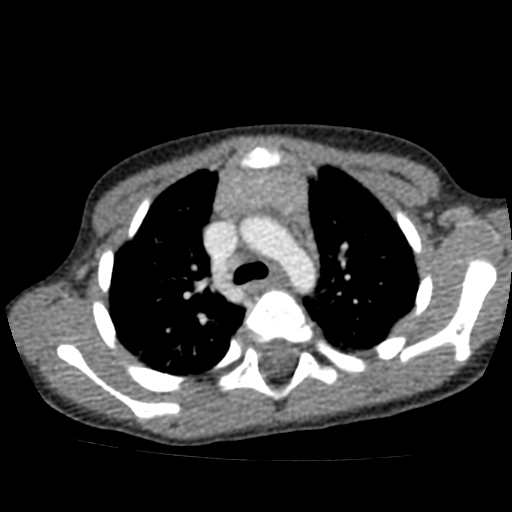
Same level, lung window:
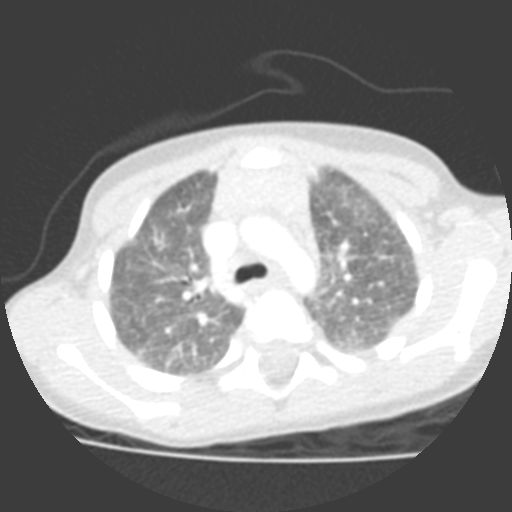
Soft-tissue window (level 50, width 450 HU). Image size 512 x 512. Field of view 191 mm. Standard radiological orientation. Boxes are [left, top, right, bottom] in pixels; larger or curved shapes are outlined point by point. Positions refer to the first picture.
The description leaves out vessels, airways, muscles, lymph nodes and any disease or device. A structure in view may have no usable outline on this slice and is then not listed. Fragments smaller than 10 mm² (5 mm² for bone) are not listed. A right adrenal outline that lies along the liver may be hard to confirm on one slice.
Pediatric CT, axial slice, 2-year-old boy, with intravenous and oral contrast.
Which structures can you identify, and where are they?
The right lung is at outline 200,171 214,176 211,208 199,229 207,266 202,276 191,280 181,293 181,299 195,301 208,292 239,308 243,314 241,322 229,335 223,355 215,363 200,371 175,373 171,366 183,355 180,342 171,349 162,368 147,360 141,349 134,352 122,342 112,317 112,275 116,255 135,240 156,200 176,183 with a hole 198,310 204,311 214,321 200,326 194,316. The thymus is at outline 274,168 296,170 305,186 307,218 317,259 308,248 301,224 290,215 261,205 252,206 223,218 214,215 218,182 226,170. Esophagus at [250, 272, 287, 295]. The spinal canal is at [259, 340, 296, 378]. Left lung: outline 325,168 348,176 379,204 402,234 415,268 417,288 412,305 389,324 380,340 368,345 349,338 331,341 307,305 326,290 322,285 322,254 310,212 312,186 320,180 with a hole 345,239 350,244 347,270 352,278 348,282 341,277 335,260 338,247. Bones at outline 62,344 72,345 80,353 86,365 95,375 107,386 122,395 139,402 174,403 179,407 179,410 176,413 164,413 161,415 157,414 147,418 139,417 127,404 98,384 79,368 62,359 57,353 58,347; [93, 302, 114, 347]; [98, 251, 113, 291]; [128, 366, 182, 391]; [129, 200, 148, 236]; [217, 340, 240, 367]; outline 249,348 257,354 257,368 264,383 276,394 281,394 291,383 299,364 300,357 305,352 313,358 321,369 330,368 334,370 336,377 331,383 327,383 308,375 285,394 277,397 252,387 224,389 220,384 221,379 244,361 246,352; [242, 147, 279, 167]; [246, 290, 311, 341]; [318, 343, 364, 371]; [377, 337, 404, 359]; [397, 212, 421, 252]; outline 475,260 483,260 489,263 495,270 496,279 485,295 481,307 469,328 467,334 469,354 467,357 463,360 456,359 456,346 451,342 446,342 403,360 401,355 410,346 430,337 435,337 443,332 454,320 458,313 462,284 466,272 470,262; [417, 276, 432, 311]. Skin surface at outline 281,122 352,126 409,140 433,155 468,188 510,207 511,277 506,305 510,304 510,309 481,373 459,392 398,415 204,446 168,446 145,441 86,425 53,407 34,383 22,359 10,325 9,310 21,292 48,274 67,254 88,196 98,180 124,158 166,140 224,127.